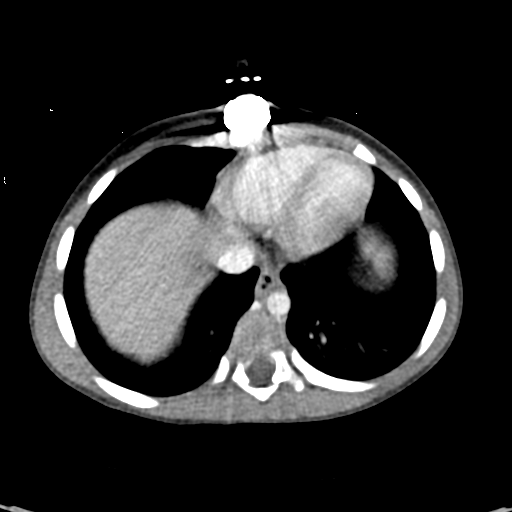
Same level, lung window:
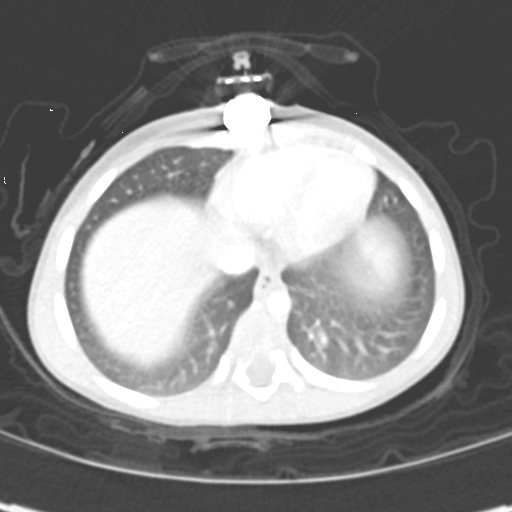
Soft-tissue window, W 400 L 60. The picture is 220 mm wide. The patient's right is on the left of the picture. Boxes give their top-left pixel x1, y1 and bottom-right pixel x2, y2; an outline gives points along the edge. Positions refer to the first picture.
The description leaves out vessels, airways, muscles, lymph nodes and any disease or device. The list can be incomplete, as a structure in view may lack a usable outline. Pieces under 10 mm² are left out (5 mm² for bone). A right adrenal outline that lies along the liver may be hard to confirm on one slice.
Pediatric CT, axial slice, 2 y, female, contrast given.
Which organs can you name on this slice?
Spinal canal, right lung, left lung, heart, esophagus, liver and stomach.
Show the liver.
Outline [162, 201, 176, 202, 194, 210, 222, 235, 223, 246, 211, 279, 189, 309, 176, 347, 159, 361, 141, 363, 115, 351, 98, 329, 86, 299, 85, 263, 96, 235, 119, 214].
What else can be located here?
Spinal canal: x1=246 y1=355 x2=275 y2=384
Right lung: outline [166, 146, 220, 148, 233, 154, 217, 171, 211, 188, 201, 201, 167, 195, 127, 207, 101, 225, 87, 245, 82, 260, 81, 288, 87, 316, 102, 344, 121, 360, 139, 369, 150, 370, 164, 364, 185, 347, 200, 302, 222, 277, 256, 270, 251, 303, 236, 320, 217, 365, 203, 381, 175, 393, 132, 389, 104, 375, 88, 358, 78, 340, 64, 293, 66, 266, 74, 236, 91, 207, 123, 171, 154, 150]
Left lung: outline [377, 171, 401, 191, 417, 213, 427, 235, 433, 264, 433, 306, 419, 340, 396, 365, 368, 377, 354, 377, 346, 371, 333, 375, 309, 361, 288, 336, 288, 317, 294, 300, 283, 281, 283, 273, 288, 269, 324, 269, 337, 280, 336, 287, 342, 294, 358, 309, 370, 313, 379, 314, 383, 306, 396, 305, 401, 300, 408, 279, 405, 242, 385, 217, 369, 215] with a hole [316, 318, 329, 339, 325, 362, 317, 354, 311, 355, 315, 346, 302, 328, 304, 325, 309, 327] with a hole [357, 335, 368, 353, 364, 356, 354, 343]
Heart: outline [293, 145, 342, 150, 368, 165, 373, 185, 365, 212, 351, 229, 326, 247, 287, 261, 278, 259, 250, 239, 225, 235, 209, 220, 206, 210, 218, 174, 229, 163, 251, 154]
Esophagus: x1=255 y1=270 x2=275 y2=297
Stomach: x1=357 y1=226 x2=396 y2=282
Bones: outline [57, 294, 60, 294, 63, 298, 65, 308, 73, 330, 73, 347, 71, 347, 64, 339, 56, 321, 54, 313, 54, 298]; x1=56 y1=226 x2=73 y2=269; x1=88 y1=170 x2=115 y2=203; outline [97, 377, 151, 398, 155, 400, 157, 404, 152, 407, 142, 408, 124, 402, 105, 391, 95, 380, 95, 378]; x1=214 y1=356 x2=228 y2=382; outline [277, 351, 281, 351, 284, 354, 287, 364, 293, 374, 297, 379, 302, 382, 303, 388, 301, 390, 296, 390, 294, 384, 289, 380, 281, 381, 277, 385, 275, 390, 266, 399, 261, 400, 246, 391, 233, 380, 232, 376, 238, 364, 241, 363, 244, 366, 244, 372, 248, 379, 249, 386, 253, 388, 267, 388, 271, 386, 273, 384, 272, 376, 276, 367, 275, 360, 271, 356, 271, 353]; outline [293, 350, 295, 350, 299, 356, 309, 365, 326, 375, 343, 380, 373, 385, 361, 391, 339, 391, 320, 385, 316, 385, 307, 380, 304, 374, 293, 362]; x1=353 y1=144 x2=375 y2=163; x1=398 y1=178 x2=422 y2=210; outline [440, 299, 443, 299, 445, 301, 445, 313, 443, 320, 435, 337, 429, 346, 424, 352, 418, 355, 417, 354, 421, 347, 422, 338, 430, 321, 434, 308]; x1=430 y1=230 x2=444 y2=271
Skin surface: outline [242, 95, 257, 96, 284, 111, 343, 120, 377, 139, 407, 165, 437, 207, 457, 259, 462, 301, 455, 334, 442, 356, 409, 385, 370, 407, 330, 419, 293, 423, 175, 424, 133, 415, 96, 401, 53, 373, 32, 338, 30, 295, 52, 227, 83, 178, 128, 136, 165, 118, 211, 110]